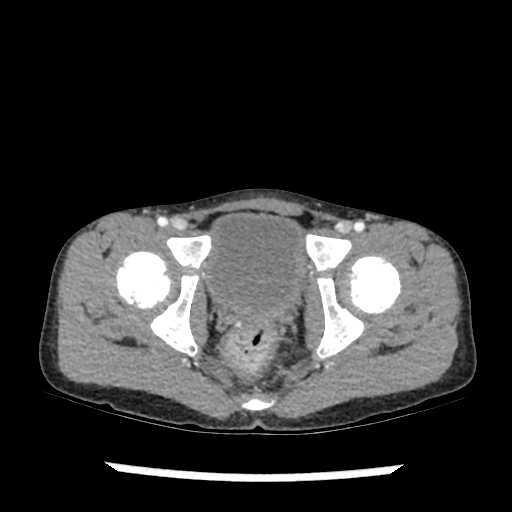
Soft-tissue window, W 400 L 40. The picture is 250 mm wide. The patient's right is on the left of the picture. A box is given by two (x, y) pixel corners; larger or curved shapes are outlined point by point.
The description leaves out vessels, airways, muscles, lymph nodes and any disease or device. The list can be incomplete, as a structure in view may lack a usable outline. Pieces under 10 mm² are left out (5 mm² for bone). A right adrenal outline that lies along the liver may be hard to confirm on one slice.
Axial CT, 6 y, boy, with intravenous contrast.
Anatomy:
Right femoral head: (116, 252)-(170, 307); about 5.6 cm² on this slice
Urinary bladder: outline (232, 214) (280, 217) (294, 221) (300, 228) (303, 262) (299, 287) (292, 302) (271, 319) (238, 314) (219, 303) (208, 288) (206, 273) (212, 228) (219, 218); about 20.7 cm² on this slice
Rectum: outline (253, 320) (270, 322) (275, 325) (276, 345) (271, 359) (261, 376) (251, 383) (246, 383) (222, 360) (220, 343) (229, 330); about 6.3 cm² on this slice
Left femoral head: (350, 257)-(400, 312); about 5.5 cm² on this slice
Other bones: outline (184, 275) (196, 275) (198, 277) (189, 314) (189, 328) (197, 346) (197, 350) (193, 355) (185, 351) (180, 351) (168, 344) (152, 330) (150, 325) (156, 317) (162, 314) (178, 299) (181, 292) (181, 278); (167, 235)-(210, 268); (243, 399)-(270, 409); (306, 234)-(351, 270); outline (319, 278) (330, 278) (333, 281) (338, 305) (346, 309) (363, 324) (363, 330) (360, 335) (344, 348) (325, 357) (320, 357) (317, 352) (325, 327) (322, 297) (317, 281)
Outer skin contour: outline (259, 188) (294, 192) (402, 218) (431, 230) (446, 241) (461, 261) (469, 289) (475, 345) (475, 366) (469, 380) (448, 395) (404, 410) (334, 429) (292, 435) (215, 431) (151, 421) (76, 399) (62, 393) (48, 381) (40, 363) (40, 336) (48, 290) (58, 255) (77, 231) (102, 216) (121, 210)